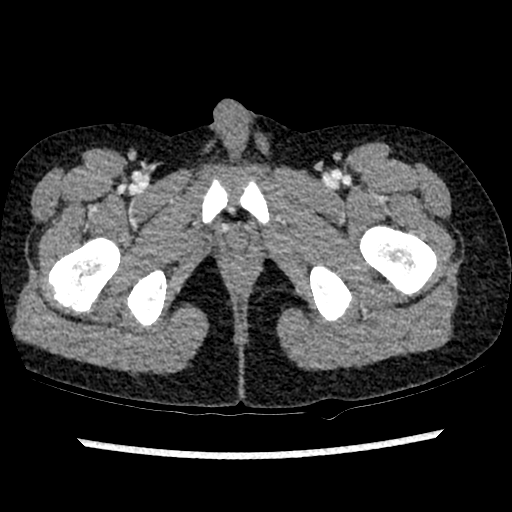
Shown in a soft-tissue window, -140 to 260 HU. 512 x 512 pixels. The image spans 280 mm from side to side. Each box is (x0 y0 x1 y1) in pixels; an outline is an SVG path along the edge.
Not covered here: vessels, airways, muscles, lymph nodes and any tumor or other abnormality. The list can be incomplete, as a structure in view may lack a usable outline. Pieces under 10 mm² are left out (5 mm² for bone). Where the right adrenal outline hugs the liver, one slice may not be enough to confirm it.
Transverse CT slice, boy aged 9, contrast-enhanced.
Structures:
[{"structure": "rectum", "location": ["(225 252 254 283)"]},
{"structure": "prostate gland", "location": ["(222 225 250 250)"]},
{"structure": "gonad", "location": ["(253 131 270 153)"]},
{"structure": "upper right femur", "location": ["outline M98 238H106L118 248L119 263L87 311L65 307L55 299L54 286L49 282L48 275L60 259Z"]},
{"structure": "upper left femur", "location": ["outline M372 227H387L412 235L432 250L435 256V267L419 289L412 293L401 292L366 261L360 248V240Z"]},
{"structure": "remaining bones", "location": ["(127 270 166 325)", "(202 180 227 222)", "outline M251 181L257 186L266 202L269 219L265 223L261 222L252 213L243 207L239 200L244 192V189Z", "(309 266 351 320)"]},
{"structure": "body surface (skin)", "location": ["outline M225 101L237 102L297 130L344 124L406 126L431 134L454 150L485 190L510 239V299L491 345L467 366L413 389L364 401H324L292 409L156 405L71 387L31 370L18 349L1 298V213L21 159L44 138L83 126L136 124L168 133L186 131L206 122L216 107Z"]}]